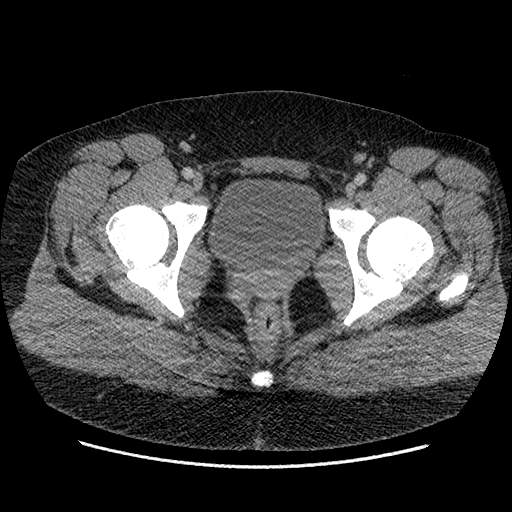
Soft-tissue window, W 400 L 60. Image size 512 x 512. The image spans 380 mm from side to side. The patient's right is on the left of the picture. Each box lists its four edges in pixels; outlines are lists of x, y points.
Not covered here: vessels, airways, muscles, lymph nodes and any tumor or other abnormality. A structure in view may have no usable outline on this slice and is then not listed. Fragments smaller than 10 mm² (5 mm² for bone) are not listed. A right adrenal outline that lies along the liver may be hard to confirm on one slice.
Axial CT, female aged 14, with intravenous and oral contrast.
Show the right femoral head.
Outline (136, 205) (151, 208) (163, 217) (168, 230) (168, 241) (162, 256) (155, 263) (140, 269) (128, 269) (114, 250) (105, 228) (115, 213).
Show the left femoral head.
Outline (393, 217) (408, 218) (421, 225) (429, 234) (433, 247) (427, 260) (412, 276) (404, 280) (381, 277) (371, 267) (367, 256) (367, 241) (372, 230); outline (458, 275) (463, 275) (467, 281) (463, 291) (459, 295) (451, 299) (440, 299) (440, 292) (448, 286) (455, 276).
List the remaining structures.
- Urinary bladder: outline (250, 179) (301, 183) (317, 193) (324, 210) (325, 233) (319, 247) (306, 260) (274, 267) (247, 268) (212, 252) (208, 227) (226, 188) (232, 182)
- Uterus and cervix: left=233, top=267, right=293, bottom=298
- Rectum: left=251, top=302, right=282, bottom=349
- Other bones: outline (177, 201) (190, 205) (203, 205) (206, 208) (203, 224) (193, 235) (178, 270) (177, 296) (184, 310) (181, 317) (163, 305) (147, 289) (137, 286) (127, 277) (129, 270) (144, 269) (158, 261) (166, 267) (171, 265) (177, 252) (177, 233) (175, 226) (166, 217) (162, 208); left=252, top=372, right=271, bottom=385; outline (346, 208) (364, 209) (375, 219) (374, 223) (361, 236) (358, 245) (357, 258) (361, 268) (366, 273) (373, 271) (383, 279) (399, 281) (403, 285) (398, 295) (380, 302) (349, 325) (343, 322) (354, 302) (353, 275) (346, 257) (344, 243) (331, 228) (329, 215) (331, 209) (344, 210)
- Skin surface: outline (255, 90) (305, 92) (384, 110) (430, 130) (472, 140) (488, 152) (510, 218) (510, 293) (485, 368) (461, 407) (449, 418) (408, 435) (339, 451) (204, 451) (147, 443) (97, 429) (53, 408) (36, 386) (16, 344) (1, 293) (1, 218) (22, 157) (55, 136) (140, 106) (178, 98)